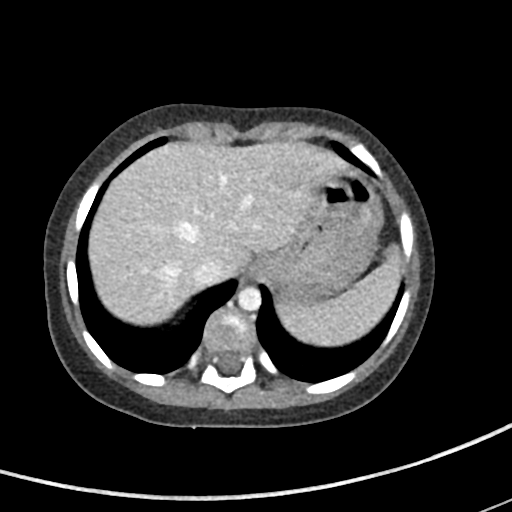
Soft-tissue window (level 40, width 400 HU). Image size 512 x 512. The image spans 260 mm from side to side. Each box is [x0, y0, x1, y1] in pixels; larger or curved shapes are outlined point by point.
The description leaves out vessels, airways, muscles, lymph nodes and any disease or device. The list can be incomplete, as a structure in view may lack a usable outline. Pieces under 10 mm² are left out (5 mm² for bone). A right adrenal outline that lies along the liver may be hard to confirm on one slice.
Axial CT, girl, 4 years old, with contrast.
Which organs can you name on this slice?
Spinal canal, right lung, left lung, esophagus, liver, spleen and stomach.
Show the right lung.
Outline 92,210 85,243 89,282 93,297 105,318 122,332 145,340 163,338 176,331 204,298 232,289 230,296 206,317 197,346 174,369 162,373 128,369 110,357 90,332 80,306 76,254 80,235; outline 159,139 163,139 164,142 148,149 133,160 126,163 136,151.
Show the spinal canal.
At [218, 352, 240, 374].
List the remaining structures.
- Left lung: outline 263,289 269,293 274,313 286,333 298,343 318,350 337,350 357,344 374,331 395,308 383,339 361,363 329,379 302,381 281,371 260,342 256,322 262,304; [334, 144, 363, 168]
- Esophagus: [247, 264, 257, 276]
- Liver: outline 278,142 314,146 335,155 348,166 345,172 333,175 314,187 307,214 291,240 282,248 252,251 248,263 236,273 229,273 214,263 198,266 192,273 195,290 166,319 136,324 114,315 97,293 89,240 102,201 116,178 139,159 172,144 237,148
- Spleen: outline 393,244 397,244 400,251 399,284 384,313 367,332 345,343 324,346 307,343 284,326 276,304 312,306 338,296 381,266 386,260 384,251
- Stomach: outline 349,170 371,185 383,211 383,225 368,264 351,284 327,299 310,304 278,302 269,285 257,280 259,270 250,254 278,251 289,245 312,208 315,188
- Bones: [67, 262, 77, 302]; outline 94,185 97,186 97,190 80,227 77,228 77,211 85,194; outline 84,332 86,332 95,341 109,360 111,367 109,368 102,363 89,348 83,335; [135, 374, 164, 386]; [192, 357, 195, 365]; outline 248,358 251,359 255,374 253,380 249,383 237,387 229,392 226,392 214,385 202,381 202,376 209,366 214,368 217,375 221,378 239,377; [227, 317, 243, 330]; [260, 353, 275, 372]; outline 350,373 352,373 354,376 344,385 333,391 325,393 311,393 307,390 310,386; [352, 145, 379, 173]; outline 405,293 408,294 408,301 405,312 394,334 386,341 392,323; [401, 215, 412, 255]
- Skin surface: outline 179,103 237,107 304,106 331,110 353,119 375,135 410,179 425,211 432,237 434,280 431,300 419,337 405,364 380,394 359,409 327,421 293,427 170,427 143,421 98,401 73,380 60,361 50,336 44,292 44,239 58,196 80,163 114,129 146,110